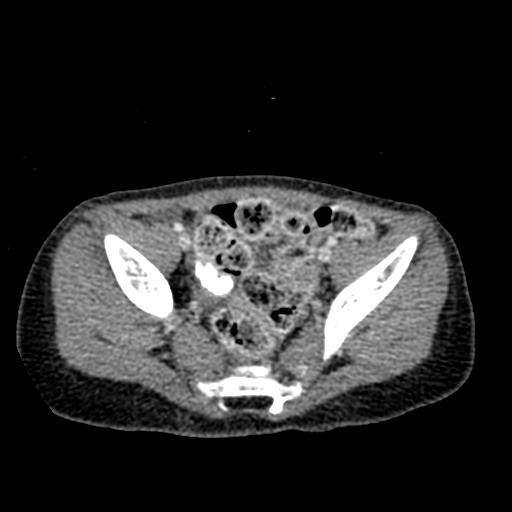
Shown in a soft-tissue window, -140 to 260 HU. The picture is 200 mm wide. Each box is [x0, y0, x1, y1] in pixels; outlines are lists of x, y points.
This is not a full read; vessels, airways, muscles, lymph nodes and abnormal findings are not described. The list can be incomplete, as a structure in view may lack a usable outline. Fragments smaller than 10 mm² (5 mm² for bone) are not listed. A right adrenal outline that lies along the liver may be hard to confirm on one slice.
Axial CT image, boy, younger than 2 years, IV and oral contrast given.
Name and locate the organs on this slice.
- Small intestine: outline 194,260 202,268 205,268 209,263 217,274 228,276 232,281 231,290 222,297 213,297 209,295 194,276
- Large intestine: outline 246,196 266,198 302,215 324,203 340,204 366,214 377,224 377,231 371,237 337,235 320,245 317,253 321,267 316,288 300,319 283,338 276,336 242,300 229,275 219,273 207,260 202,265 194,253 193,239 200,211 219,200
- Urinary bladder: outline 187,252 191,253 192,255 191,275 201,289 210,298 220,300 229,296 234,290 240,300 225,301 220,303 208,313 204,311 198,304 188,287 186,273
- Rectum: outline 229,303 238,303 246,307 274,335 278,344 271,353 263,357 250,358 237,354 220,343 210,328 207,318 214,310
- Bones: outline 109,234 117,236 139,252 164,277 172,298 172,309 166,317 161,318 144,311 124,293 106,253 104,240; outline 251,366 263,366 268,368 268,372 265,376 282,386 289,387 299,383 301,391 298,395 285,400 282,404 281,411 272,413 269,409 274,399 270,395 242,394 221,396 215,393 209,396 198,387 200,382 219,382 231,376 236,376 239,373 238,368; outline 412,236 417,242 415,250 397,283 348,332 337,350 325,359 324,328 333,301 344,288
- Skin surface: outline 241,174 307,178 414,204 432,214 457,247 474,312 475,355 465,381 443,399 393,419 325,432 195,438 97,427 73,421 56,412 32,379 16,336 22,289 30,266 48,234 68,212 95,196 198,177